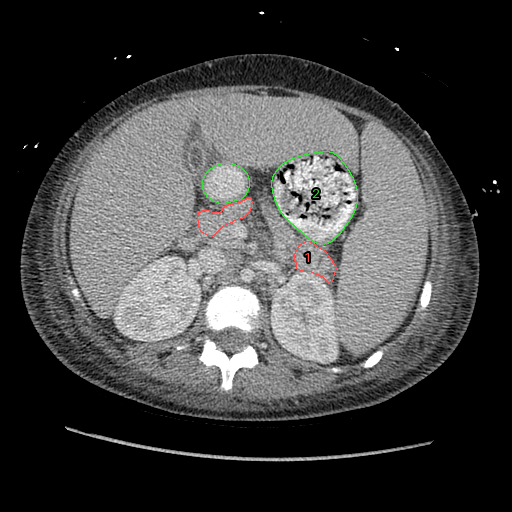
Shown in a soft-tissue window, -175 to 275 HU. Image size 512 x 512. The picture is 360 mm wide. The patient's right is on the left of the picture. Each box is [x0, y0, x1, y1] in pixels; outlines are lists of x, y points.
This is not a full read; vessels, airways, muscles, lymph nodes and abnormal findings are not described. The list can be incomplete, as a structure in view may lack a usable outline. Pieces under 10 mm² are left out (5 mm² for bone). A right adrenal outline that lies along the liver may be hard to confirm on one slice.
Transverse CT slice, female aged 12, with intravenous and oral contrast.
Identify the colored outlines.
1: pancreas
2: stomach
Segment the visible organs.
Liver: outline 212,94 301,97 332,106 357,132 357,173 330,150 290,157 267,172 252,171 232,161 214,163 194,120 185,132 182,145 183,165 195,195 191,223 167,249 133,274 117,297 112,316 101,319 87,302 70,260 71,216 83,172 104,139 132,115 165,100
Right kidney: outline 165,255 182,258 190,276 199,285 201,293 197,311 189,325 178,335 156,342 135,341 123,335 116,327 116,304 136,273
Duodenum: outline 192,226 199,234 201,239 200,243 192,251 183,252 178,249 177,244 179,240 188,233
Gallbladder: [184, 122, 209, 185]
Pancreas: outline 248,197 251,198 252,203 249,212 244,217 236,219 224,225 212,236 200,231 197,220 198,212 201,210 219,212 224,206 239,202; [294, 241, 336, 283]
Stomach: [202, 163, 249, 203]; outline 322,151 333,152 341,159 357,189 357,203 351,218 332,241 324,244 309,239 282,215 271,187 272,176 282,163 297,156
Vertebral canal: [216, 328, 246, 352]
Small bowel: outline 265,195 271,197 273,204 280,217 294,233 293,240 288,247 288,256 286,259 279,258 272,253 273,239 264,220 259,204 260,198
Left kidney: outline 301,272 318,277 332,293 334,328 340,349 334,361 318,363 302,359 284,348 272,330 272,299 295,274
Spleen: outline 366,120 376,121 387,128 413,160 427,206 428,243 423,281 409,312 389,337 366,355 356,357 338,338 335,304 342,246 363,212 360,138
Bone: outline 206,340 213,342 216,348 223,352 229,359 234,354 243,351 248,346 251,346 255,351 257,363 250,368 238,368 233,375 231,387 229,389 225,389 222,387 222,373 220,368 216,365 207,366 199,358 204,349; [206, 286, 259, 331]; [364, 351, 382, 367]; [420, 282, 431, 308]
Body surface (skin): outline 240,54 280,54 309,60 380,92 404,110 430,137 471,210 479,277 467,327 454,350 437,368 385,401 354,411 296,421 221,421 177,415 120,397 84,380 56,357 30,318 20,279 24,231 40,184 66,141 98,110 140,84 194,64